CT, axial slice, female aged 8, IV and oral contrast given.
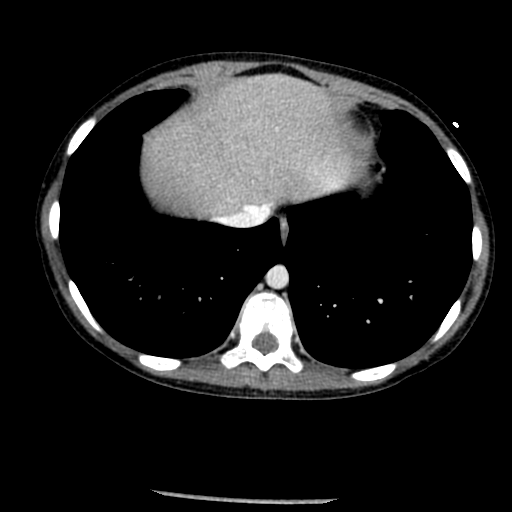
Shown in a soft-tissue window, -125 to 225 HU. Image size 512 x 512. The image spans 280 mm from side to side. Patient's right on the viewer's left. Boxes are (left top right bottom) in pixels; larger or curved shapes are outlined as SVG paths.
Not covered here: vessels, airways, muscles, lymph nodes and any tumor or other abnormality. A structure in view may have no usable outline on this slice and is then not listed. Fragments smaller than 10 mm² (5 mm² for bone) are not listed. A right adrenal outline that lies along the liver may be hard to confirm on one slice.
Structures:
- Right lung: outline M158 90H180L183 94L166 115L139 135L135 176L146 211L167 220L205 222L239 229L261 226L274 218L282 247L281 259L245 296L225 338L212 349L187 357L146 353L110 334L94 316L71 277L60 243V197L72 155L113 110L135 96Z
- Liver: outline M275 73L330 86L357 106L370 141L372 188L365 192L341 191L272 208L253 207L218 218H184L155 211L144 194L139 176L143 135L181 106L213 88L237 78Z
- Spinal canal: (252 333 277 353)
- Esophagus: (279 211 288 245)
- Left lung: outline M394 110L405 112L427 128L465 184L471 208V264L459 294L432 333L416 349L379 365H334L317 359L304 346L298 332L290 302V272L282 258L290 233L288 213L295 206L336 197L350 199L363 207L376 203L388 186V160L378 149L384 128L381 114Z
- Bones: (49 202 59 237); outline M90 120L93 121L92 127L77 147L69 153L68 147L75 133L83 124Z; outline M70 282H72L75 285L98 329L95 328L88 321L72 297L69 288Z; (140 356 178 370); outline M262 293L280 298L288 309L292 328L289 343L294 357L301 364L298 371H292L280 362L274 363L267 369H261L248 360L230 367L222 362L223 356L236 348L240 342L242 335L240 324L246 304L250 298Z with a hole M264 331L272 333L280 345L275 352L265 356L251 346L253 339Z; outline M390 364L394 367L393 369L382 378L374 380H359L354 377V374L358 372Z; outline M457 301L459 302V312L456 318L446 331L436 339L435 338L440 330L444 319L452 306Z; (448 150 469 181); (472 228 481 258)
- Skin surface: outline M226 51L287 54L338 64L387 79L426 104L461 145L476 172L489 207L495 243L494 265L489 290L477 318L460 343L444 358L386 389L355 397L323 400L218 397L165 387L127 371L89 345L66 320L44 272L35 226L42 181L58 148L75 123L93 105L137 73L182 56Z